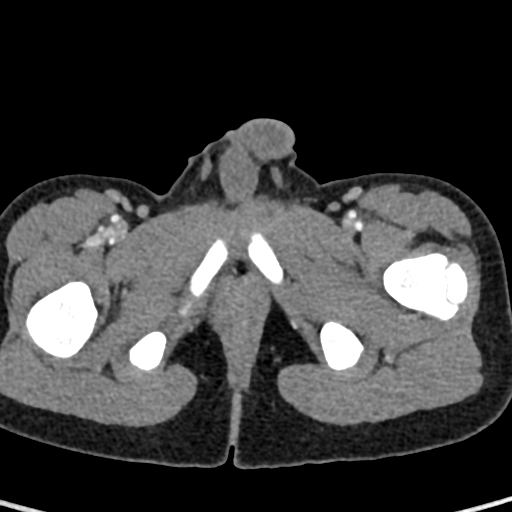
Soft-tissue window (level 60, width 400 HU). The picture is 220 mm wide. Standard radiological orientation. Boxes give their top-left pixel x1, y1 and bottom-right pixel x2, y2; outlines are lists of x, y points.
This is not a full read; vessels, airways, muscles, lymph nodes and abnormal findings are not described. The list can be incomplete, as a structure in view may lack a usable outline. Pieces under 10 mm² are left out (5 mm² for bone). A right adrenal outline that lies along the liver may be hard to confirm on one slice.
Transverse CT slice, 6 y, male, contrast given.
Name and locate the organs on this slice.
Right proximal femur at outline [72, 282, 80, 282, 87, 286, 97, 311, 93, 327, 80, 347, 68, 356, 58, 356, 36, 342, 28, 327, 27, 319, 29, 312, 37, 303]. Prostate: x1=227 y1=285 x2=255 y2=315. Rectum: x1=231 y1=317 x2=250 y2=345. The left proximal femur is at outline [431, 254, 440, 254, 448, 263, 457, 264, 465, 278, 465, 295, 456, 305, 456, 311, 449, 317, 438, 317, 408, 307, 391, 295, 384, 286, 384, 273, 392, 264]. Other bones at x1=130 y1=331 x2=165 y2=370; outline [217, 240, 221, 240, 223, 242, 227, 252, 226, 258, 212, 276, 203, 291, 199, 295, 195, 295, 191, 290, 192, 277, 203, 261, 209, 249]; outline [254, 234, 261, 235, 275, 256, 282, 271, 282, 276, 279, 282, 274, 282, 268, 278, 249, 256, 248, 246, 252, 241, 251, 238]; x1=320 y1=321 x2=363 y2=370. Skin surface at outline [256, 119, 270, 119, 283, 124, 293, 137, 300, 162, 317, 177, 339, 179, 384, 172, 420, 174, 451, 184, 477, 204, 493, 227, 510, 269, 507, 273, 511, 300, 510, 408, 479, 433, 428, 451, 371, 461, 261, 470, 228, 465, 190, 468, 119, 461, 53, 447, 1, 431, 1, 207, 31, 186, 63, 175, 111, 176, 151, 188, 164, 187, 204, 147, 233, 128].